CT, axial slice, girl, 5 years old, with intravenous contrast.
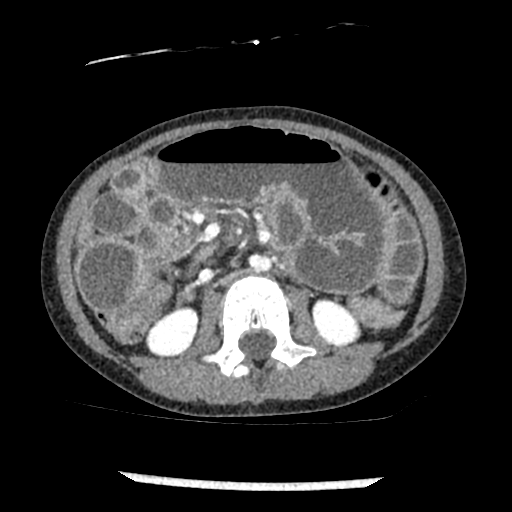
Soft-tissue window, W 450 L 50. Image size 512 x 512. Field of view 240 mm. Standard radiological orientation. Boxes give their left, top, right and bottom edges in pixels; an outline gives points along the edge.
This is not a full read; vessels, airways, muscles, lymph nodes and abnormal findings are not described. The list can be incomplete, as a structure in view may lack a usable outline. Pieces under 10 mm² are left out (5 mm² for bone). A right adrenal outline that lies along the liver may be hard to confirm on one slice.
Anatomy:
[{"structure": "small bowel", "location": ["outline (239, 124) (277, 127) (322, 138) (356, 164) (370, 166) (390, 181) (413, 218) (421, 243) (421, 271) (406, 301) (392, 303) (381, 297) (373, 285) (353, 293) (334, 293) (298, 284) (291, 278) (284, 256) (271, 247) (271, 232) (254, 208) (211, 201) (181, 210) (179, 216) (195, 233) (189, 251) (180, 259) (164, 263) (155, 279) (130, 302) (115, 309) (98, 310) (84, 300) (76, 283) (74, 262) (83, 246) (98, 233) (90, 220) (90, 212) (98, 197) (111, 188) (113, 175) (130, 161) (149, 156) (184, 136)"]},
{"structure": "large bowel", "location": ["outline (94, 195) (96, 195) (96, 197) (91, 204) (88, 212) (88, 219) (93, 227) (93, 233) (80, 247) (78, 247) (76, 245) (76, 233) (78, 225) (86, 206)", "outline (159, 280) (167, 282) (171, 286) (172, 292) (169, 299) (163, 305) (160, 317) (151, 323) (144, 337) (139, 342) (133, 344) (120, 342) (96, 318) (95, 313) (98, 311) (113, 312) (124, 308) (142, 291)", "outline (215, 240) (219, 240) (219, 246) (201, 262) (193, 277) (189, 279) (184, 279) (184, 269) (194, 252) (202, 245)", "left=346, top=295, right=405, bottom=328"]},
{"structure": "right kidney", "location": ["left=146, top=308, right=197, bottom=355"]},
{"structure": "left kidney", "location": ["left=313, top=300, right=359, bottom=345"]},
{"structure": "bone", "location": ["outline (248, 276) (263, 277) (277, 284) (287, 299) (292, 341) (299, 346) (313, 348) (315, 354) (303, 357) (290, 367) (271, 355) (277, 343) (276, 337) (267, 328) (251, 326) (237, 341) (244, 355) (239, 363) (248, 370) (245, 374) (236, 377) (231, 373) (228, 376) (221, 371) (217, 362) (205, 359) (206, 356) (214, 355) (224, 342) (222, 319) (226, 294) (236, 281)"]},
{"structure": "body surface (skin)", "location": ["outline (260, 106) (294, 107) (329, 116) (373, 136) (412, 161) (436, 187) (457, 227) (465, 262) (463, 300) (449, 331) (423, 361) (390, 385) (353, 403) (321, 412) (273, 417) (202, 417) (167, 411) (139, 399) (98, 373) (66, 344) (56, 330) (44, 302) (41, 283) (46, 229) (59, 199) (74, 178) (99, 156) (129, 138) (162, 122) (195, 112)"]}]